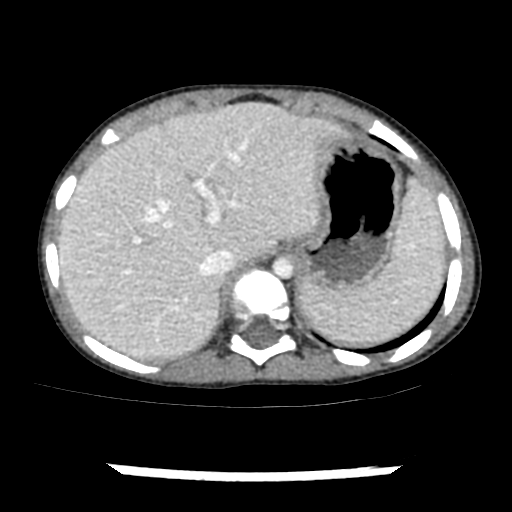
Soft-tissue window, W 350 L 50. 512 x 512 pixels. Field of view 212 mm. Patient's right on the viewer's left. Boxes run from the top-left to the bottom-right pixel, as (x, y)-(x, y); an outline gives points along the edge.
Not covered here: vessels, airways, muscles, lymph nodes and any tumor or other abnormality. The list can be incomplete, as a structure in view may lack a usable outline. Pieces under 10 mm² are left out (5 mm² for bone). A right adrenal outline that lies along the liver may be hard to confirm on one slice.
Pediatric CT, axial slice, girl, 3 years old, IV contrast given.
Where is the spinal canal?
At (242, 317)-(278, 348).
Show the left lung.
Outline (432, 312) (433, 313) (427, 322) (416, 333) (402, 342) (393, 345) (391, 344) (403, 337) (406, 337) (417, 326) (420, 325).
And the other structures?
- Liver: outline (245, 102) (267, 103) (295, 114) (327, 118) (352, 132) (352, 137) (331, 140) (320, 150) (316, 187) (321, 216) (317, 228) (311, 233) (290, 237) (271, 251) (229, 272) (221, 283) (215, 327) (205, 342) (191, 353) (153, 364) (109, 347) (77, 320) (68, 305) (62, 284) (60, 226) (84, 172) (109, 148) (143, 128) (185, 114)
- Spleen: outline (410, 176) (424, 183) (439, 211) (447, 254) (445, 277) (439, 292) (422, 318) (387, 341) (364, 348) (332, 343) (299, 315) (295, 305) (296, 281) (304, 277) (323, 286) (347, 289) (377, 277) (390, 259)
- Stomach: outline (355, 138) (370, 142) (396, 160) (403, 187) (383, 266) (361, 284) (336, 286) (313, 277) (291, 246) (295, 240) (313, 235) (322, 223) (319, 176) (323, 148) (329, 143)
- Bones: (46, 244)-(59, 285); (56, 176)-(75, 208); outline (86, 336) (96, 340) (106, 347) (140, 364) (150, 366) (155, 368) (156, 370) (141, 373) (116, 365) (95, 353) (86, 343) (84, 339); (102, 130)-(117, 143); outline (234, 336) (238, 336) (248, 346) (256, 350) (263, 350) (276, 344) (283, 336) (287, 336) (292, 340) (294, 343) (294, 347) (292, 349) (276, 353) (267, 358) (262, 363) (257, 363) (250, 357) (243, 355) (232, 348) (232, 338); (235, 270)-(288, 319); (334, 350)-(368, 365); outline (376, 121) (401, 138) (412, 149) (416, 157) (413, 158) (406, 155) (388, 141) (372, 133) (370, 129) (374, 122); (391, 330)-(430, 361); outline (441, 194) (448, 199) (457, 218) (460, 234) (460, 243) (458, 248) (450, 242) (444, 227) (444, 223) (438, 204) (438, 197); (444, 260)-(461, 313)
- Skin surface: outline (198, 84) (303, 84) (330, 88) (375, 106) (423, 142) (457, 187) (479, 245) (479, 294) (469, 319) (460, 331) (437, 351) (409, 367) (344, 385) (259, 385) (213, 390) (163, 387) (117, 375) (82, 355) (56, 324) (40, 282) (37, 241) (49, 193) (73, 153) (107, 118) (153, 94)